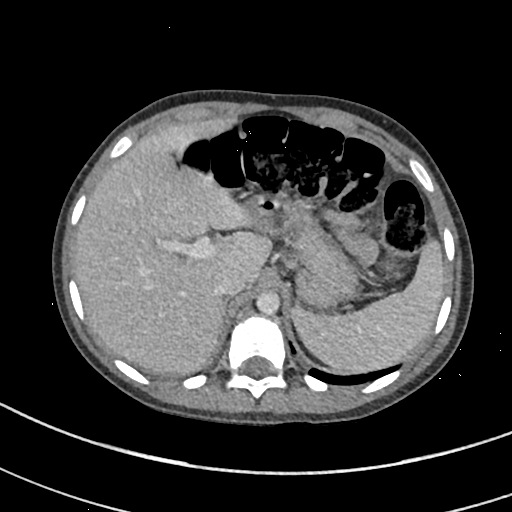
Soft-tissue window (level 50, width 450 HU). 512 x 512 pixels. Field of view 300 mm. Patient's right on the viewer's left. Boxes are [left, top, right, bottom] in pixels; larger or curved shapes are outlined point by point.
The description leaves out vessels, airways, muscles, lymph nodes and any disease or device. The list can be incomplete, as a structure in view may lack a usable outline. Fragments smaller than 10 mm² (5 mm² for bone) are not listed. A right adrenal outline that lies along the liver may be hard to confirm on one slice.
Axial CT image, 10-year-old girl, contrast given.
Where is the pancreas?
Outline 285,249 290,250 295,255 307,272 307,278 304,283 300,286 296,285 293,272 282,263 281,257.
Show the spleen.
Outline 435,238 439,241 442,257 441,298 431,327 411,352 388,365 344,370 325,364 306,348 292,321 290,308 293,305 321,315 338,315 399,293 414,277 423,248.
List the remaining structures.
Spinal canal: [243, 356, 270, 378]
Left lung: outline 314,369 333,376 359,376 361,374 367,376 370,373 380,371 384,371 384,373 375,378 368,378 360,383 329,383 327,381 323,381 315,377 311,373 311,371
Liver: outline 236,116 234,122 216,133 184,141 173,154 173,165 179,171 193,172 209,180 234,200 252,224 252,227 242,229 269,237 271,250 251,284 223,296 215,343 206,360 184,374 159,373 112,351 89,323 73,267 80,221 103,174 141,138 173,125 with a hole 226,229 238,231 224,237 218,233
Stomach: outline 262,194 277,196 297,205 332,237 361,284 361,291 355,298 328,310 315,309 300,299 296,291 308,281 310,273 307,267 287,241 264,232 246,206 247,200
Small intestine: outline 323,206 332,208 338,214 356,216 364,223 371,232 378,249 377,256 371,265 362,268 345,250 335,236 324,226 318,216 318,210
Large intestine: outline 266,113 332,126 373,142 387,155 385,176 388,179 404,177 416,183 426,207 428,238 418,253 411,257 408,271 402,278 385,280 381,277 375,266 379,245 374,233 359,216 338,212 327,199 305,200 254,188 231,193 201,173 177,166 176,154 186,142 211,136 248,116
Right adrenal gland: outline 228,295 230,297 226,301 225,316 222,331 219,336 224,302
Skeleton: [69, 281, 83, 318]; [71, 196, 85, 223]; [111, 137, 131, 157]; outline 116,360 119,360 133,368 147,380 147,383 139,382 126,375 116,365; [183, 375, 205, 388]; outline 280,373 285,385 283,387 268,387 258,397 254,396 247,388 228,386 228,383 232,379 234,374 238,376 245,375 258,381 269,376 277,377; [229, 316, 284, 369]; [304, 375, 326, 391]; outline 393,372 399,372 399,374 392,382 374,391 363,391 376,380; outline 410,161 417,162 425,170 433,187 431,191 428,190 417,178 412,170; outline 447,297 450,299 450,309 445,323 441,329 438,332 436,332 435,330 437,317 439,315 442,304; [443, 229, 454, 259]
Outer skin contour: outline 212,89 313,94 363,104 403,126 438,167 459,208 469,238 473,295 467,324 455,351 432,378 406,397 357,421 332,425 291,423 261,426 191,419 157,411 132,398 101,375 73,343 58,309 52,279 54,233 72,183 99,145 128,117 166,96